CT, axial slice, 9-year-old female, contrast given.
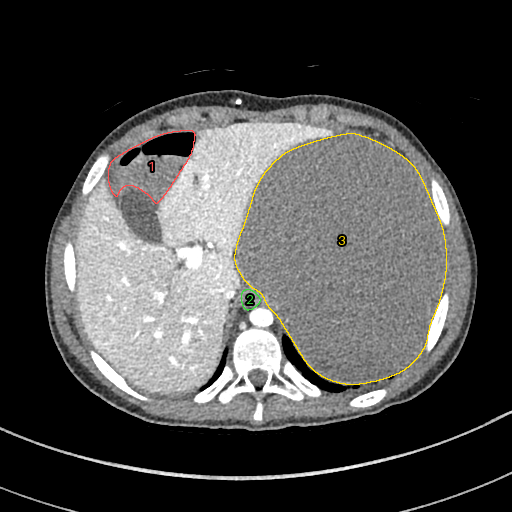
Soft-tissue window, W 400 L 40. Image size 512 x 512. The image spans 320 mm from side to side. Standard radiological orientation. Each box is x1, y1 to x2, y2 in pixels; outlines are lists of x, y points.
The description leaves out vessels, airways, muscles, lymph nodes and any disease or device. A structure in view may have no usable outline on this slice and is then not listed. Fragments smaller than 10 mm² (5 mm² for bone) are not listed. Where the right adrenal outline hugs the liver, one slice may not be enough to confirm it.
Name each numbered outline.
1: large bowel
2: esophagus
3: stomach
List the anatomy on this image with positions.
Liver at outline [246, 122, 297, 123, 328, 129, 332, 134, 304, 141, 283, 151, 254, 184, 232, 249, 232, 264, 240, 283, 225, 293, 228, 303, 223, 318, 222, 345, 210, 376, 189, 391, 168, 393, 143, 389, 124, 378, 107, 361, 91, 341, 82, 322, 77, 287, 77, 243, 84, 213, 103, 178, 128, 230, 143, 243, 164, 246, 159, 208, 192, 157, 197, 135, 208, 128]. Large bowel: outline [180, 130, 194, 132, 193, 148, 171, 186, 157, 203, 132, 185, 124, 186, 117, 196, 112, 193, 108, 182, 108, 168, 115, 157, 154, 136]. Gallbladder: x1=120 y1=187 x2=163 y2=245. Stomach: outline [346, 133, 375, 140, 402, 155, 415, 167, 440, 220, 446, 248, 443, 288, 421, 353, 399, 373, 359, 384, 339, 383, 315, 372, 303, 359, 262, 295, 243, 279, 234, 260, 254, 190, 271, 164, 293, 148]. Esophagus at x1=241 y1=289 x2=260 y2=310. Vertebral canal: x1=248 y1=369 x2=267 y2=385. Left lung: outline [284, 337, 287, 337, 289, 339, 293, 349, 301, 359, 307, 370, 312, 372, 324, 382, 328, 384, 335, 384, 340, 387, 340, 389, 336, 391, 329, 391, 313, 383, 305, 374, 304, 371, 288, 358, 284, 351, 284, 346, 282, 343]. Bone: x1=64 y1=244 x2=76 y2=289; outline [101, 157, 105, 157, 107, 159, 107, 163, 103, 170, 103, 173, 92, 188, 88, 192, 84, 193, 83, 187, 86, 178, 94, 164]; outline [92, 352, 97, 354, 117, 374, 122, 377, 125, 383, 133, 391, 146, 399, 140, 399, 129, 394, 110, 381, 95, 364, 91, 355]; outline [226, 366, 231, 371, 231, 378, 208, 401, 195, 401, 195, 397, 215, 382, 222, 374]; outline [250, 329, 264, 330, 276, 339, 281, 356, 277, 373, 279, 376, 295, 385, 284, 372, 285, 365, 289, 363, 303, 378, 319, 390, 319, 395, 310, 396, 302, 391, 303, 397, 296, 400, 274, 391, 264, 392, 263, 387, 268, 379, 268, 373, 265, 369, 254, 367, 247, 372, 247, 378, 254, 388, 253, 391, 241, 391, 233, 395, 227, 402, 222, 402, 219, 398, 220, 395, 238, 377, 234, 364, 236, 340, 242, 332]; x1=254 y1=403 x2=262 y2=420; x1=350 y1=390 x2=385 y2=407; outline [445, 295, 447, 296, 448, 300, 446, 317, 436, 342, 429, 350, 427, 348, 427, 344, 430, 327, 440, 301]; outline [433, 181, 436, 182, 441, 188, 446, 199, 449, 211, 449, 220, 447, 223, 444, 223, 441, 219, 435, 206, 432, 195]. The body surface (skin) is at outline [211, 90, 238, 90, 275, 97, 323, 94, 367, 104, 402, 123, 446, 176, 471, 232, 477, 261, 477, 284, 471, 321, 458, 354, 421, 394, 354, 421, 270, 433, 166, 427, 142, 421, 108, 404, 89, 390, 67, 366, 50, 331, 44, 288, 48, 239, 62, 203, 90, 155, 121, 123, 166, 100].